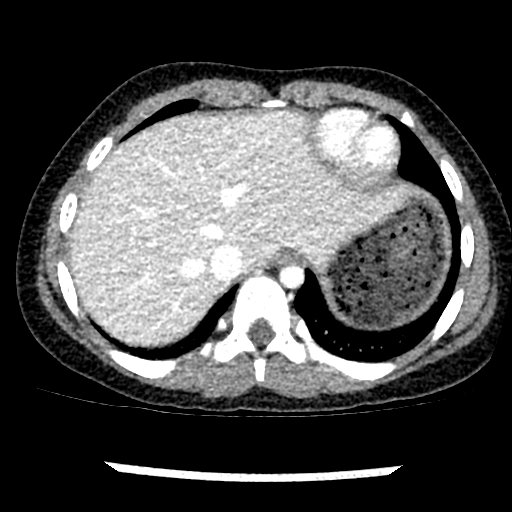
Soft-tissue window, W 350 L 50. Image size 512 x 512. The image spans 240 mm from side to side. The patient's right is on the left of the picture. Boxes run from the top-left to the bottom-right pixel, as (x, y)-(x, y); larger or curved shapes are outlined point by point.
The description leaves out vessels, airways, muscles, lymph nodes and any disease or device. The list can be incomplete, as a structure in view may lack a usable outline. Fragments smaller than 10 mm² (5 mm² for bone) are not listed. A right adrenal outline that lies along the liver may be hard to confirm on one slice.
Axial CT, 7-year-old girl, IV contrast given.
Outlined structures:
- Spinal canal: (250, 326)-(270, 344)
- Right lung: outline (180, 100) (193, 100) (195, 101) (196, 106) (192, 110) (166, 117) (143, 127) (139, 126) (145, 120) (162, 108); outline (231, 290) (234, 291) (233, 297) (227, 308) (217, 319) (209, 335) (192, 348) (179, 348) (175, 350) (173, 349) (194, 331) (217, 301)
- Left lung: outline (309, 274) (311, 274) (315, 280) (317, 290) (321, 298) (321, 302) (329, 317) (328, 322) (319, 321) (318, 317) (315, 314) (309, 317) (305, 316) (301, 314) (296, 308) (296, 297) (306, 283) (306, 279); outline (393, 120) (402, 124) (425, 149) (439, 169) (453, 201) (458, 225) (457, 263) (451, 292) (446, 300) (441, 299) (441, 297) (454, 265) (456, 251) (452, 222) (442, 200) (433, 191) (402, 174) (400, 170) (402, 136); (424, 304)-(443, 322)
- Heart: outline (338, 105) (370, 109) (396, 132) (400, 151) (393, 183) (367, 193) (359, 192) (332, 176) (312, 156) (307, 145) (310, 109)
- Esophagus: outline (282, 248) (288, 248) (299, 253) (302, 258) (301, 261) (298, 264) (293, 263) (281, 267) (272, 266) (270, 264) (271, 259)
- Liver: outline (286, 107) (299, 108) (309, 116) (306, 150) (339, 184) (364, 195) (390, 185) (412, 186) (423, 191) (410, 194) (375, 219) (336, 239) (324, 253) (320, 270) (315, 269) (298, 250) (288, 246) (278, 248) (267, 261) (228, 288) (197, 326) (174, 343) (162, 347) (131, 345) (101, 328) (80, 298) (73, 272) (72, 246) (84, 194) (106, 158) (140, 130) (182, 114)
- Stomach: outline (419, 193) (429, 193) (437, 199) (450, 231) (449, 266) (439, 293) (424, 312) (397, 327) (363, 330) (347, 325) (332, 313) (322, 292) (320, 275) (328, 250) (339, 239) (372, 223)
- Bones: outline (60, 262) (62, 262) (67, 268) (73, 282) (73, 286) (76, 293) (76, 305) (78, 309) (76, 315) (68, 306) (61, 291) (57, 275) (57, 265); outline (69, 194) (73, 194) (76, 197) (76, 212) (69, 227) (65, 231) (62, 231) (59, 225) (60, 209) (64, 200); (87, 137)-(111, 170); outline (114, 350) (145, 360) (172, 361) (175, 364) (173, 368) (163, 376) (155, 378) (145, 377) (120, 365) (112, 357) (110, 353); (201, 344)-(211, 355); outline (255, 277) (268, 278) (283, 291) (290, 316) (288, 331) (297, 343) (303, 345) (305, 352) (303, 361) (297, 363) (278, 350) (266, 349) (276, 333) (264, 317) (256, 318) (245, 332) (254, 347) (252, 351) (243, 350) (227, 361) (219, 361) (214, 357) (216, 345) (223, 341) (233, 329) (232, 318) (241, 288) (250, 278); (219, 320)-(225, 327); (254, 359)-(265, 381); (263, 100)-(285, 107); outline (300, 320) (303, 321) (307, 328) (311, 341) (318, 348) (328, 354) (347, 361) (370, 364) (389, 363) (394, 367) (381, 377) (373, 380) (361, 380) (353, 378) (325, 362) (320, 362) (317, 359) (313, 359) (310, 356) (306, 341) (296, 332) (296, 327); (401, 112)-(413, 125); outline (459, 290) (463, 291) (463, 298) (460, 308) (454, 320) (440, 336) (434, 339) (434, 331) (442, 313) (453, 295); outline (442, 160) (445, 160) (454, 169) (459, 178) (462, 188) (462, 195) (460, 199) (457, 199) (452, 193) (444, 177) (440, 165); (461, 225)-(474, 266)
- Skin surface: outline (184, 61) (269, 69) (317, 66) (373, 68) (414, 85) (447, 115) (481, 160) (510, 213) (510, 301) (492, 350) (475, 373) (437, 393) (345, 411) (303, 415) (202, 411) (152, 405) (122, 396) (69, 369) (40, 345) (20, 309) (15, 277) (22, 224) (40, 179) (70, 135) (114, 89) (144, 70)